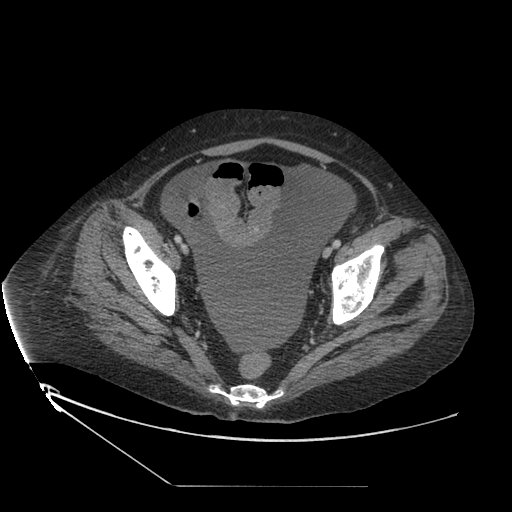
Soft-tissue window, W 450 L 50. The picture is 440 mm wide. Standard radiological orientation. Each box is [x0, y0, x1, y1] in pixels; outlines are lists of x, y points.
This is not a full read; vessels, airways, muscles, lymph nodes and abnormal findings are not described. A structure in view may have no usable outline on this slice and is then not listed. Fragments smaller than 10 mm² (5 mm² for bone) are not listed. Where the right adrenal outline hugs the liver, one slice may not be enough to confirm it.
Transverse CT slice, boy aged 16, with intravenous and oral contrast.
Structures:
[{"structure": "small intestine", "location": ["outline 192,193 197,197 199,201 200,212 199,215 193,221 187,222 182,217 182,207 187,197", "outline 227,159 273,162 279,164 285,174 285,184 280,190 281,201 273,213 271,226 258,241 238,249 228,247 218,237 205,196 209,172 217,163"]},
{"structure": "rectum", "location": ["outline 255,352 266,352 270,355 272,361 268,368 261,374 251,379 246,379 240,374 238,362 242,356"]},
{"structure": "bones", "location": ["outline 127,226 138,230 158,257 174,273 176,285 175,308 171,315 163,314 152,305 142,292 128,265 123,243 123,233", "outline 245,384 250,384 261,388 269,396 273,395 278,390 281,390 283,393 279,397 268,400 262,407 259,408 256,406 256,402 247,402 240,400 238,401 238,404 234,405 226,396 221,393 212,392 209,389 211,386 217,386 227,394 230,394 230,389 232,387", "outline 374,244 382,245 384,250 380,257 380,273 373,297 367,306 354,318 341,324 336,324 332,319 333,290 331,273 337,265 359,255"]},
{"structure": "skin surface", "location": ["outline 229,108 304,112 335,122 376,150 425,205 455,249 473,296 471,333 450,364 421,385 369,407 281,424 220,421 181,413 77,369 63,365 33,365 25,359 1,296 1,283 18,258 83,194 156,138 186,120"]}]